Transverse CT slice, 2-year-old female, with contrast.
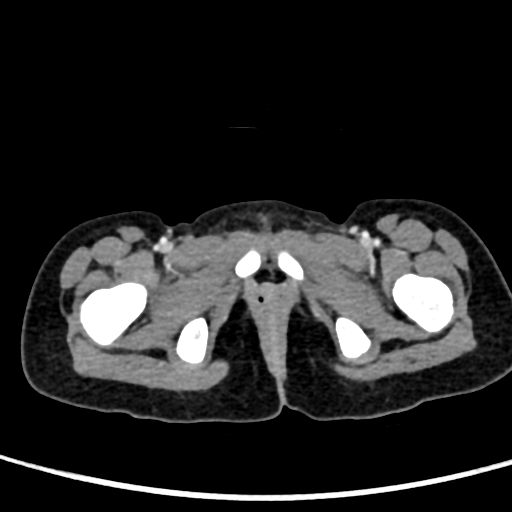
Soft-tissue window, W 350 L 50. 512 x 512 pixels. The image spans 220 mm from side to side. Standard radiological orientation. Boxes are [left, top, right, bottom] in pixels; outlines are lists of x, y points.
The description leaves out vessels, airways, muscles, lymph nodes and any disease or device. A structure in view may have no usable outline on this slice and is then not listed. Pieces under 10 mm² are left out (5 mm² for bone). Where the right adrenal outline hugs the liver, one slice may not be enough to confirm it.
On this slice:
Upper right femur at outline 122,283 137,283 145,287 147,293 145,307 117,338 105,345 99,344 84,329 80,312 81,304 95,290. The upper left femur is at outline 407,273 416,274 420,277 437,278 449,288 453,297 453,315 447,325 441,330 436,332 426,331 405,314 394,301 392,297 394,282 397,278. Remaining bones: [176, 318, 207, 363]; [235, 251, 260, 277]; [278, 252, 302, 279]; [336, 318, 370, 357]. Body surface (skin): outline 386,198 424,200 452,211 479,236 510,279 510,376 477,391 376,419 321,421 285,413 250,424 196,424 168,423 64,407 38,392 25,375 20,338 32,284 52,247 68,231 85,221 126,211 148,212 181,221 225,204 250,200 288,202 330,216 341,216 365,202.